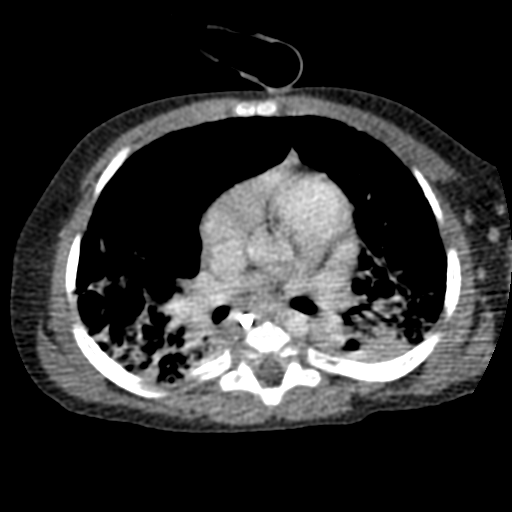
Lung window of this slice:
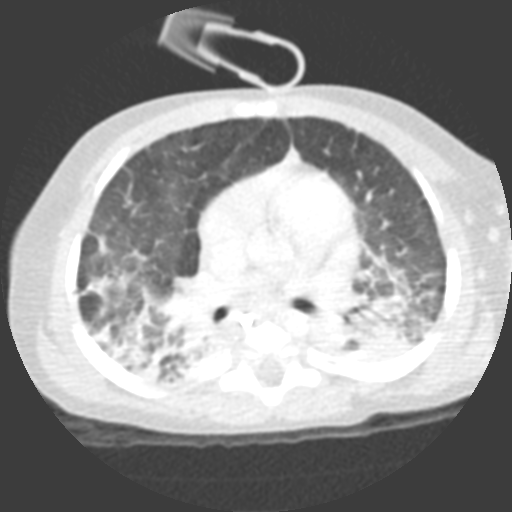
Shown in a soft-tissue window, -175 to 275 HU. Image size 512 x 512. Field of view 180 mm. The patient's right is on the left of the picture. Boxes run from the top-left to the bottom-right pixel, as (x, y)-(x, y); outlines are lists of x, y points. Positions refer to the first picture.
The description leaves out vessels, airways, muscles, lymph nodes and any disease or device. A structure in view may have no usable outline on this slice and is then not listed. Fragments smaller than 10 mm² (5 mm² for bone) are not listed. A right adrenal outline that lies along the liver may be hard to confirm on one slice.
Axial CT image, boy under 2 years old, IV and oral contrast given.
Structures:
- Right lung: outline (250, 117) (276, 117) (281, 120) (281, 160) (235, 182) (208, 205) (198, 225) (201, 248) (197, 272) (190, 277) (178, 277) (173, 291) (164, 299) (156, 299) (144, 291) (141, 311) (118, 337) (112, 336) (108, 325) (94, 329) (86, 323) (80, 314) (76, 283) (80, 248) (98, 199) (112, 177) (133, 154) (167, 134) (228, 118); (145, 309)-(164, 335)
- Heart: outline (280, 170) (319, 174) (328, 179) (347, 201) (358, 250) (351, 273) (340, 283) (313, 291) (245, 291) (221, 282) (208, 269) (203, 253) (203, 232) (213, 205) (234, 186)
- Esophagus: (234, 307)-(260, 330)
- Vertebral canal: (257, 354)-(284, 380)
- Left lung: outline (302, 116) (335, 120) (366, 134) (385, 146) (419, 186) (433, 215) (445, 255) (445, 291) (435, 319) (414, 311) (412, 289) (399, 279) (386, 259) (364, 241) (357, 228) (355, 206) (342, 188) (324, 171) (304, 163) (293, 148) (283, 154) (282, 121); (360, 255)-(370, 267)
- Bone: (65, 236)-(79, 298); outline (76, 325) (82, 327) (98, 347) (124, 372) (140, 378) (139, 383) (143, 388) (163, 394) (157, 397) (140, 395) (118, 385) (106, 377) (90, 362) (78, 345) (73, 331); outline (126, 148) (127, 152) (124, 158) (100, 190) (96, 193) (96, 185) (102, 174) (118, 153); (191, 350)-(230, 379); outline (243, 361) (250, 368) (262, 388) (279, 387) (282, 384) (287, 366) (293, 361) (304, 370) (315, 370) (320, 379) (313, 386) (302, 384) (294, 385) (283, 393) (278, 403) (268, 405) (258, 394) (251, 391) (241, 389) (222, 389) (220, 385) (222, 376) (236, 370); (236, 102)-(275, 114); outline (267, 321) (280, 328) (289, 336) (289, 340) (279, 349) (279, 351) (281, 352) (285, 348) (290, 347) (296, 350) (296, 353) (284, 357) (282, 357) (278, 352) (273, 351) (260, 353) (254, 347) (246, 342) (247, 335) (255, 328); outline (435, 334) (438, 334) (439, 338) (432, 350) (422, 361) (405, 374) (386, 381) (357, 379) (317, 367) (308, 360) (308, 350) (311, 348) (316, 352) (330, 357) (355, 359) (356, 361) (366, 363) (386, 361) (403, 355) (421, 344) (428, 336); outline (416, 170) (425, 180) (438, 203) (441, 211) (440, 219) (434, 212) (415, 174); (445, 250)-(460, 315)
- Body surface (skin): outline (287, 84) (349, 88) (398, 102) (432, 122) (495, 169) (509, 223) (511, 269) (499, 333) (473, 389) (466, 395) (438, 405) (379, 411) (353, 423) (235, 433) (166, 431) (99, 419) (69, 411) (46, 395) (28, 372) (12, 331) (12, 258) (22, 226) (72, 149) (98, 125) (148, 102) (184, 94) (255, 90)